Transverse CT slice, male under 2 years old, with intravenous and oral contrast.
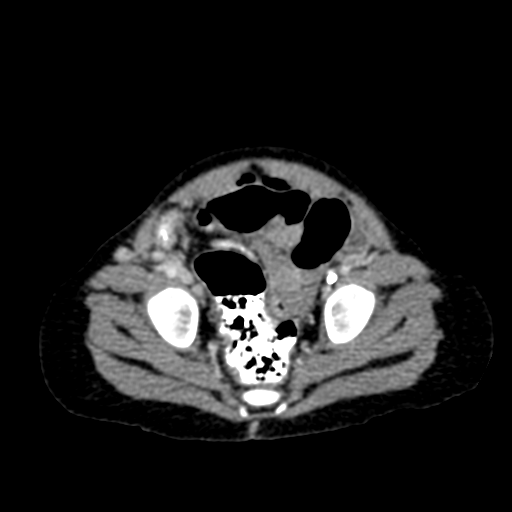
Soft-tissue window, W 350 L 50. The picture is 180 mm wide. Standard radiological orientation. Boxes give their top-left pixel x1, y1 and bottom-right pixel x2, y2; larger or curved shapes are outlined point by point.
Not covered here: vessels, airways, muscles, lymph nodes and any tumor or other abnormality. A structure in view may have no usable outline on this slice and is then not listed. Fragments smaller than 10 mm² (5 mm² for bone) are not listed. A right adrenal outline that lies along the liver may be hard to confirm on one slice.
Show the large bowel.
Outline [214, 239, 227, 240, 243, 246, 261, 263, 267, 275, 267, 290, 262, 307, 222, 311, 196, 278, 191, 260, 200, 250, 209, 249, 212, 246, 210, 242]; area 5.0 cm².
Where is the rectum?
Outline [250, 308, 258, 309, 273, 319, 293, 318, 299, 324, 289, 369, 280, 383, 261, 387, 241, 385, 232, 378, 224, 364, 216, 331, 218, 321, 227, 312]; area 6.3 cm².
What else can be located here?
Small bowel: outline [246, 170, 282, 178, 314, 194, 346, 197, 356, 205, 365, 220, 369, 247, 363, 251, 344, 252, 331, 262, 319, 284, 314, 305, 307, 313, 277, 317, 264, 309, 270, 288, 269, 274, 256, 253, 242, 243, 186, 222, 188, 251, 179, 243, 168, 250, 153, 244, 157, 218, 165, 209, 187, 198, 210, 192]; area 19.3 cm²
Bone: outline [167, 288, 179, 288, 185, 291, 193, 298, 197, 307, 195, 336, 186, 347, 179, 347, 167, 341, 160, 334, 148, 313, 149, 300]; x1=240 y1=407 x2=247 y2=416; x1=244 y1=390 x2=278 y2=404; x1=276 y1=404 x2=285 y2=413; outline [350, 284, 355, 284, 372, 293, 374, 298, 373, 308, 366, 323, 355, 336, 345, 342, 335, 343, 328, 336, 326, 329, 324, 318, 326, 302, 339, 288]
Body surface (skin): outline [250, 145, 296, 148, 335, 165, 418, 244, 432, 263, 441, 270, 462, 274, 473, 282, 491, 311, 494, 341, 489, 359, 472, 389, 432, 407, 402, 409, 335, 431, 240, 442, 171, 439, 138, 427, 88, 419, 67, 411, 52, 396, 40, 369, 37, 334, 42, 312, 54, 290, 106, 239, 133, 219, 179, 171, 209, 154]